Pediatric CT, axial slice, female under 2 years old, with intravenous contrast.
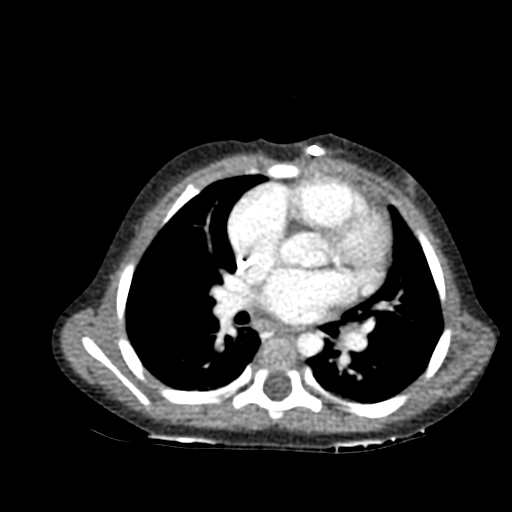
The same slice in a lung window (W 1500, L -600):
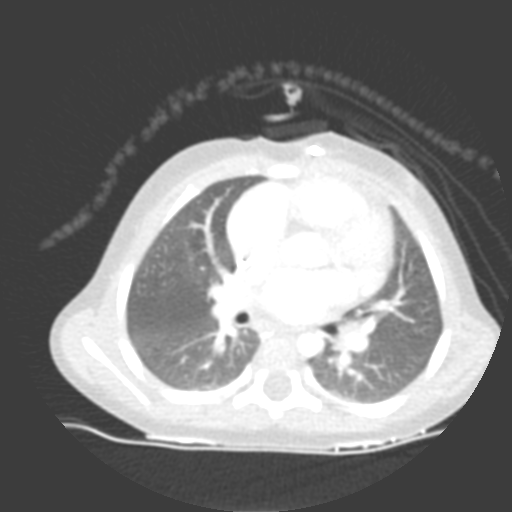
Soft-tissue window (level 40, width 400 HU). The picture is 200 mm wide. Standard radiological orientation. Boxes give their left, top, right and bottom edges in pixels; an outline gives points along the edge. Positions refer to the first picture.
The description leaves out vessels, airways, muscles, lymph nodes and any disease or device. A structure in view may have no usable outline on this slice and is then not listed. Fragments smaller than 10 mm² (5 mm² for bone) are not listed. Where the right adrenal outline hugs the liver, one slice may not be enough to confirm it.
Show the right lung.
Outline (238, 175) (260, 175) (263, 180) (246, 191) (229, 213) (226, 231) (235, 270) (226, 273) (210, 292) (215, 301) (213, 314) (221, 329) (229, 330) (236, 314) (245, 312) (257, 333) (259, 346) (242, 372) (228, 383) (206, 390) (177, 389) (156, 378) (144, 366) (130, 342) (125, 321) (130, 285) (147, 247) (178, 210) (210, 183); area 27.9 cm².
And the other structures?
- Vertebral canal: left=265, top=376, right=289, bottom=399
- Left lung: outline (396, 220) (406, 226) (425, 258) (439, 303) (441, 332) (425, 367) (409, 383) (383, 399) (360, 400) (325, 387) (314, 374) (309, 360) (329, 346) (334, 353) (327, 361) (336, 368) (339, 376) (346, 374) (357, 381) (363, 379) (354, 366) (354, 356) (367, 349) (370, 335) (382, 316) (394, 312) (402, 303) (401, 289) (389, 299) (374, 298) (394, 264); area 14.7 cm²
- Heart: outline (311, 175) (346, 180) (372, 194) (388, 216) (392, 247) (385, 276) (368, 296) (330, 316) (298, 319) (276, 313) (258, 298) (233, 251) (229, 220) (237, 202) (251, 189) (275, 180); area 28.6 cm²
- Esophagus: left=260, top=319, right=289, bottom=334
- Left nipple area: left=402, top=173, right=416, bottom=196
- Bone: outline (85, 337) (89, 338) (116, 369) (147, 399) (147, 404) (144, 404) (111, 369) (88, 352) (82, 341) (82, 339); left=118, top=272, right=130, bottom=317; left=119, top=340, right=143, bottom=379; outline (248, 366) (251, 370) (249, 379) (242, 385) (238, 386) (224, 402) (219, 405) (212, 402) (198, 404) (175, 403) (170, 401) (162, 393) (164, 390) (187, 392) (216, 391) (228, 386) (238, 379); outline (189, 187) (191, 187) (196, 192) (190, 197) (187, 203) (180, 205) (173, 215) (166, 219) (168, 212); outline (275, 340) (286, 341) (297, 350) (301, 386) (311, 396) (320, 401) (321, 407) (318, 411) (305, 406) (294, 406) (283, 409) (279, 417) (273, 418) (267, 408) (257, 403) (249, 402) (238, 408) (234, 406) (234, 398) (246, 391) (254, 383) (255, 376) (259, 371) (260, 359) (266, 347) with a hole (272, 372) (282, 372) (291, 378) (292, 392) (280, 402) (271, 401) (262, 391) (265, 376); left=272, top=166, right=295, bottom=176; outline (306, 369) (310, 371) (313, 379) (321, 389) (337, 398) (348, 402) (353, 402) (361, 405) (369, 405) (384, 402) (402, 396) (404, 396) (405, 399) (397, 408) (381, 417) (368, 417) (359, 415) (355, 412) (347, 412) (340, 408) (338, 403) (326, 400) (318, 389) (307, 383) (305, 379); left=423, top=242, right=444, bottom=298; left=426, top=330, right=450, bottom=377
- Body surface (skin): outline (306, 130) (331, 132) (388, 156) (423, 186) (441, 212) (475, 293) (499, 331) (487, 365) (465, 402) (432, 425) (422, 437) (377, 450) (367, 451) (358, 447) (334, 453) (222, 450) (207, 448) (188, 437) (173, 440) (150, 437) (73, 385) (54, 360) (50, 343) (52, 328) (61, 312) (93, 278) (130, 204) (153, 174) (180, 152) (204, 142) (256, 138) (279, 141)